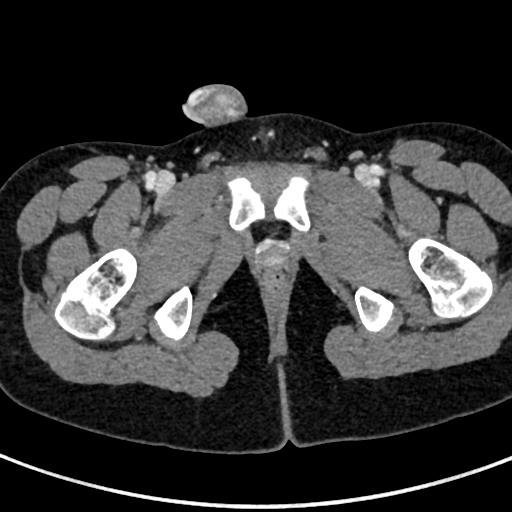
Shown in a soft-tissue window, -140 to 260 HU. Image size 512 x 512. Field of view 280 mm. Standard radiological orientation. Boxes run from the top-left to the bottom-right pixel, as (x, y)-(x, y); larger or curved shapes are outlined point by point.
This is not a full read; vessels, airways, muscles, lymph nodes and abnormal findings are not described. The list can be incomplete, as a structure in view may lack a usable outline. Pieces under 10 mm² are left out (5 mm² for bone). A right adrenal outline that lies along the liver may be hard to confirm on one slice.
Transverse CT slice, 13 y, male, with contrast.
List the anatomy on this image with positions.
- Right proximal femur: outline (120, 248) (135, 258) (137, 270) (130, 287) (109, 309) (115, 323) (114, 329) (102, 339) (83, 339) (69, 333) (59, 325) (54, 314) (66, 287) (99, 258)
- Prostate: (259, 246)-(287, 269)
- Rectum: (262, 270)-(287, 295)
- Left proximal femur: outline (422, 238) (437, 241) (471, 260) (491, 280) (490, 297) (469, 316) (445, 318) (434, 312) (430, 293) (408, 259) (411, 245)
- Other bones: (154, 286)-(192, 339); (228, 178)-(264, 230); (274, 177)-(310, 231); (355, 287)-(393, 331)
- Outer skin contour: outline (211, 84) (234, 88) (251, 109) (263, 115) (280, 112) (302, 114) (362, 133) (414, 122) (452, 122) (476, 128) (510, 145) (510, 401) (428, 429) (386, 439) (319, 447) (287, 447) (263, 455) (218, 457) (131, 445) (77, 431) (43, 419) (1, 393) (1, 181) (31, 158) (66, 144) (111, 140) (151, 145) (175, 140) (190, 128) (186, 113) (188, 97) (195, 90)